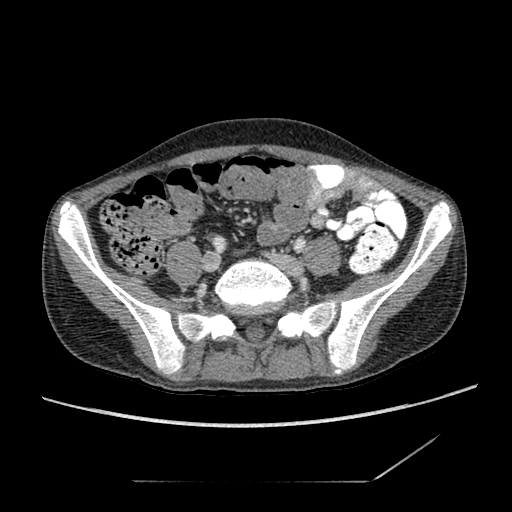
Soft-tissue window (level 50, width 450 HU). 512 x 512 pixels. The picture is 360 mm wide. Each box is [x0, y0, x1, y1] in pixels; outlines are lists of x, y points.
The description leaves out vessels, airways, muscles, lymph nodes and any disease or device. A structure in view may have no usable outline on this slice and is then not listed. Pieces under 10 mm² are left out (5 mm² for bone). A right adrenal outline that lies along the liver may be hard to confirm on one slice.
Pediatric CT, axial slice, 14 y, boy, with intravenous and oral contrast.
Outlined structures:
The large intestine is at outline 150,174 160,177 167,196 151,219 164,249 164,262 160,271 155,274 137,275 126,271 115,262 108,236 99,220 99,212 103,202 111,194; [349, 223, 396, 274]. Small intestine: outline 242,154 274,156 309,164 334,164 367,174 399,198 406,218 405,233 399,240 387,224 372,221 353,238 343,242 331,229 317,229 308,224 283,244 261,247 256,240 256,228 262,222 274,219 273,210 279,201 276,198 270,202 228,199 214,190 203,192 203,212 193,222 188,234 163,239 154,217 169,200 165,174 177,167. Bones: outline 66,202 79,211 94,257 105,275 138,301 169,313 173,331 183,346 180,366 175,371 167,373 169,370 166,367 158,367 141,326 126,305 82,261 59,233 60,209; [178, 314, 235, 339]; outline 244,261 263,262 277,268 289,281 290,287 285,297 275,302 265,301 251,306 244,303 232,305 225,302 216,292 216,285 226,271 235,264; [278, 302, 335, 336]; outline 441,202 444,202 449,209 447,215 451,225 450,230 423,262 378,306 360,338 355,362 349,367 337,367 330,358 328,339 339,321 341,303 387,285 403,272 415,253 430,212. The skin surface is at outline 242,118 283,118 318,126 440,189 452,199 463,225 467,275 457,316 441,339 421,353 360,381 330,389 265,395 234,391 173,393 136,379 114,375 81,361 69,352 50,323 42,291 44,233 55,203 68,191 182,132 203,124.